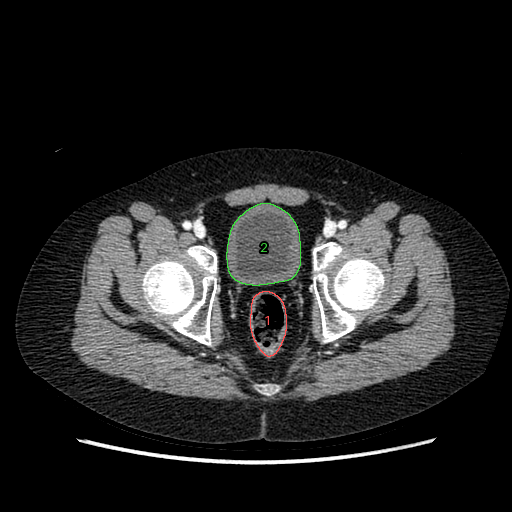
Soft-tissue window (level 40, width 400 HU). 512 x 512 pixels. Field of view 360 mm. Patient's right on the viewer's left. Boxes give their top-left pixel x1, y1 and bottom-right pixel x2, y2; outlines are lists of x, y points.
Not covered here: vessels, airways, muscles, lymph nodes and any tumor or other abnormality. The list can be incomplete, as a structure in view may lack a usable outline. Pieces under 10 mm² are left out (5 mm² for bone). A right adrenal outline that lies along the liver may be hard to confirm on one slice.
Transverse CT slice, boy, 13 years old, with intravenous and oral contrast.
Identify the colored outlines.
1: rectum
2: bladder
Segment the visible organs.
- Head of the right femur: x1=143 y1=262 x2=193 y2=313
- Bladder: outline [260, 203, 270, 203, 281, 208, 295, 222, 299, 232, 300, 265, 291, 279, 252, 285, 241, 283, 230, 275, 226, 252, 234, 222, 246, 210]
- Rectum: x1=250 y1=291 x2=286 y2=356
- Head of the left femur: x1=334 y1=260 x2=384 y2=309
- Remaining bones: outline [196, 246, 207, 248, 215, 255, 216, 259, 216, 269, 212, 274, 215, 280, 216, 289, 209, 315, 208, 343, 202, 343, 181, 333, 173, 325, 174, 322, 202, 299, 204, 293, 203, 280, 211, 274, 188, 253, 190, 249]; x1=314 y1=242 x2=341 y2=271; outline [318, 274, 322, 274, 327, 279, 327, 292, 329, 297, 344, 311, 350, 314, 355, 320, 353, 328, 350, 331, 330, 341, 326, 341, 322, 332, 322, 318, 314, 291, 314, 278]
- Body surface (skin): outline [249, 147, 313, 150, 349, 160, 446, 204, 479, 232, 499, 261, 510, 283, 510, 294, 491, 354, 473, 381, 421, 413, 355, 435, 312, 443, 250, 441, 205, 445, 151, 435, 112, 421, 64, 395, 27, 365, 16, 338, 18, 300, 35, 258, 69, 215, 87, 202, 175, 162, 219, 150]